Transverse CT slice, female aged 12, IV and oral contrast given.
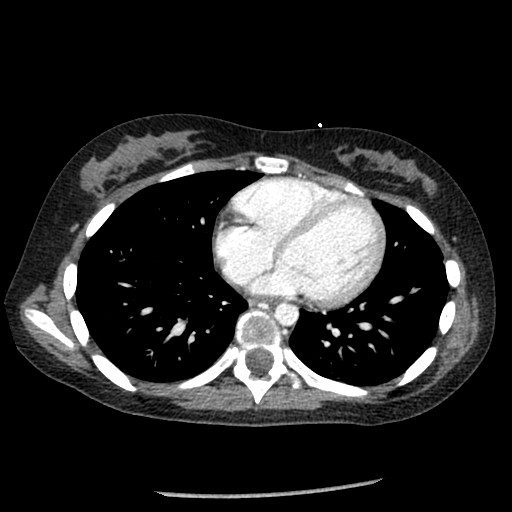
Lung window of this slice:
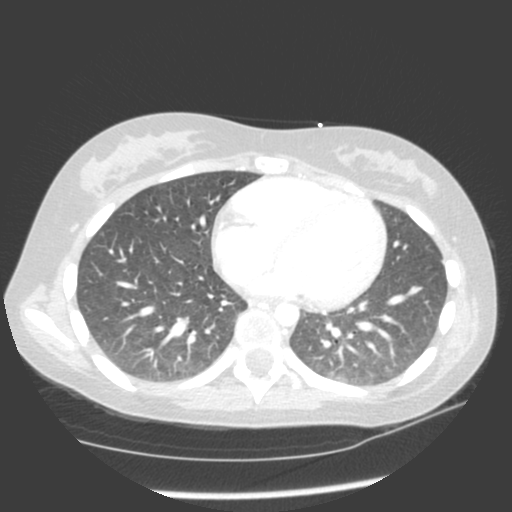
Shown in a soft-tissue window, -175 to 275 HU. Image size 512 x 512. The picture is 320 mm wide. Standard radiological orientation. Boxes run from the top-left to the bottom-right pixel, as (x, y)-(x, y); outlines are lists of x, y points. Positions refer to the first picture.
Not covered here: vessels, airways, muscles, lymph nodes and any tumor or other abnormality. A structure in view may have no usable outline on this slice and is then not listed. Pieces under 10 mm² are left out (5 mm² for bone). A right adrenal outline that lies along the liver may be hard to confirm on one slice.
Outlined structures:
The spinal canal is at outline (253, 348) (265, 348) (269, 350) (274, 357) (273, 364) (269, 370) (261, 377) (254, 376) (247, 367) (245, 362) (246, 353). The right lung is at outline (222, 170) (258, 175) (221, 206) (211, 229) (213, 270) (245, 301) (246, 307) (235, 317) (233, 334) (225, 348) (195, 374) (155, 380) (128, 373) (98, 344) (78, 306) (76, 290) (82, 252) (111, 215) (141, 190) (194, 174) with a hole (118, 281) (127, 281) (136, 287) (124, 288) (116, 283) with a hole (146, 305) (152, 305) (154, 311) (147, 316) (137, 316) with a hole (186, 316) (189, 323) (184, 333) (162, 345) (161, 341) (175, 319) with a hole (193, 329) (196, 340) (188, 349) (185, 341) with a hole (148, 347) (154, 350) (151, 359) (145, 355); about 94.9 cm² on this slice. The left lung is at outline (377, 202) (404, 212) (432, 239) (441, 253) (447, 293) (427, 346) (400, 373) (374, 383) (332, 370) (319, 373) (296, 354) (290, 345) (290, 337) (303, 313) (327, 316) (339, 310) (351, 314) (366, 309) (366, 300) (355, 306) (353, 302) (380, 272) (388, 241) (386, 224) with a hole (413, 285) (421, 289) (398, 304) (391, 306) (387, 303) (390, 297) (405, 294) with a hole (384, 313) (395, 323) (384, 322) (380, 318) with a hole (328, 319) (344, 335) (349, 331) (354, 335) (347, 342) (357, 351) (356, 354) (345, 347) (342, 361) (334, 353) (339, 341) (325, 329) with a hole (360, 320) (370, 321) (386, 331) (391, 339) (387, 341) (374, 330) (360, 330) (355, 325) with a hole (322, 338) (329, 339) (332, 345) (324, 348) (319, 341) with a hole (367, 341) (376, 346) (376, 354) (366, 345); about 51.0 cm² on this slice. The heart is at outline (280, 175) (310, 180) (367, 200) (381, 220) (385, 243) (379, 267) (371, 281) (342, 305) (323, 309) (290, 297) (247, 293) (229, 282) (218, 268) (215, 239) (229, 201) (245, 186); about 68.8 cm² on this slice. The esophagus is at (265, 298)-(280, 307). Right breast at outline (170, 129) (200, 129) (209, 136) (210, 144) (188, 159) (169, 163) (145, 163) (119, 184) (101, 193) (88, 192) (80, 185) (82, 167) (94, 155) (130, 134); about 17.4 cm² on this slice. Left breast: outline (346, 143) (376, 146) (394, 150) (411, 157) (437, 182) (439, 186) (437, 200) (434, 201) (425, 192) (395, 174) (362, 172) (345, 167) (336, 159) (333, 149) (340, 144); about 10.3 cm² on this slice. Skeleton at outline (27, 310) (36, 310) (45, 314) (53, 322) (58, 330) (71, 341) (73, 346) (71, 348) (69, 347) (50, 333) (37, 326) (27, 316) (27, 314) (29, 313); outline (70, 264) (73, 264) (76, 267) (76, 284) (72, 295) (69, 298) (67, 298) (63, 290) (63, 276) (65, 269); outline (72, 311) (77, 311) (81, 315) (87, 328) (88, 337) (84, 345) (79, 341) (73, 330) (70, 320) (70, 314); outline (108, 204) (113, 204) (113, 209) (110, 214) (91, 235) (86, 235) (86, 229) (88, 224) (93, 217); outline (95, 355) (99, 355) (109, 361) (128, 379) (130, 384) (135, 389) (132, 391) (125, 389) (108, 378) (95, 364) (92, 357); (161, 164)-(193, 180); outline (253, 311) (265, 312) (273, 317) (280, 330) (279, 347) (282, 350) (290, 350) (306, 367) (319, 376) (357, 387) (366, 393) (360, 396) (347, 396) (310, 385) (285, 358) (282, 363) (287, 371) (279, 376) (257, 403) (249, 388) (234, 374) (236, 358) (213, 379) (199, 386) (181, 388) (181, 384) (212, 367) (228, 349) (233, 347) (239, 351) (244, 349) (237, 338) (237, 325) (243, 315) with a hole (253, 347) (265, 348) (273, 355) (273, 365) (268, 372) (271, 376) (269, 381) (253, 380) (248, 377) (250, 371) (245, 365) (244, 356) (245, 352); outline (260, 157) (285, 160) (287, 163) (286, 168) (284, 171) (276, 173) (263, 171) (256, 164) (256, 160); (345, 183)-(362, 195); outline (429, 348) (435, 348) (436, 350) (431, 362) (414, 378) (400, 385) (399, 383) (406, 371); outline (407, 206) (414, 207) (427, 218) (434, 230) (432, 233) (424, 229) (412, 218) (407, 211); outline (449, 302) (453, 302) (455, 306) (454, 318) (451, 325) (443, 333) (440, 329) (439, 321) (442, 310); outline (449, 260) (454, 261) (458, 265) (460, 272) (460, 280) (456, 286) (453, 286) (447, 278) (446, 262). Outer skin contour: outline (157, 114) (197, 114) (266, 130) (364, 128) (400, 138) (432, 158) (469, 201) (483, 231) (493, 268) (493, 335) (475, 370) (431, 409) (394, 423) (241, 427) (125, 413) (52, 379) (36, 368) (16, 343) (5, 296) (42, 203) (65, 165) (88, 142) (114, 126).